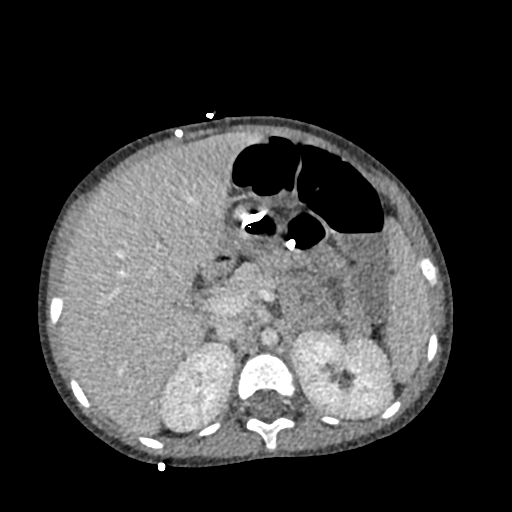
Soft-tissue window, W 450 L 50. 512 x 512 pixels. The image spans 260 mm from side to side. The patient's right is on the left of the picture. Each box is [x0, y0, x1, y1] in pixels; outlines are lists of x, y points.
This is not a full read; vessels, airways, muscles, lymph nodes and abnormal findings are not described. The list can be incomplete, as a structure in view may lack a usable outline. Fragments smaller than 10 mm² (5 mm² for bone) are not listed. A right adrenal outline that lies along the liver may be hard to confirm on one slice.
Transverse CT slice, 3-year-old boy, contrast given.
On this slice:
Spinal canal at [248, 389, 283, 418]. Liver: outline 238,131 253,131 262,136 243,145 231,160 225,181 223,235 212,260 193,283 192,298 205,334 201,343 172,369 159,390 157,414 160,422 157,431 151,436 141,435 118,425 103,413 80,386 66,360 61,323 63,272 68,248 76,226 94,195 123,169 178,144. The spleen is at outline 388,216 401,225 411,243 427,284 430,306 429,333 423,357 415,375 403,383 399,383 392,373 386,339 392,270 384,226. Stomach: [226, 201, 282, 255]. Pancreas: [223, 263, 263, 294]. The duodenum is at outline 223,240 232,249 239,253 239,258 234,267 223,278 219,280 207,280 202,276 202,273 216,256. Small intestine: outline 295,210 306,210 315,215 334,244 349,259 351,292 370,327 369,337 360,335 342,340 321,329 295,331 280,312 277,294 266,286 261,268 245,260 271,245 278,238 286,217. Large intestine: outline 271,135 296,138 344,155 377,190 383,207 383,232 390,265 384,323 373,324 362,313 352,290 351,260 335,243 317,215 302,207 268,206 235,189 228,180 236,154 249,143. Right kidney at outline 207,341 221,342 235,355 236,372 227,403 219,415 206,425 188,431 171,429 158,413 160,391 172,371. Left kidney: outline 308,331 327,333 341,342 357,337 374,342 385,354 389,366 393,388 389,406 362,419 335,417 316,409 306,396 290,358 294,340. Bones: [50, 298, 62, 322]; [71, 380, 89, 407]; [140, 437, 162, 448]; [199, 423, 219, 435]; [238, 354, 293, 399]; outline 253,418 266,424 271,424 279,418 285,418 290,420 293,423 293,425 291,427 285,427 280,429 275,434 275,446 273,448 269,448 264,438 257,431 249,429 247,427 248,421; [322, 416, 338, 424]; [382, 402, 399, 418]; [420, 259, 435, 283]; [428, 335, 437, 360]. Skin surface at outline 229,116 272,116 312,124 356,145 399,179 427,218 445,261 453,307 450,351 441,380 422,410 403,427 376,441 324,455 271,457 206,467 162,467 132,458 105,443 75,417 58,393 44,360 38,330 42,258 64,202 102,160 148,134 207,118.